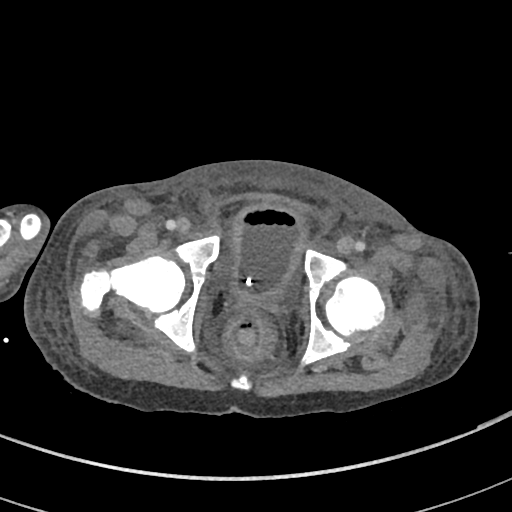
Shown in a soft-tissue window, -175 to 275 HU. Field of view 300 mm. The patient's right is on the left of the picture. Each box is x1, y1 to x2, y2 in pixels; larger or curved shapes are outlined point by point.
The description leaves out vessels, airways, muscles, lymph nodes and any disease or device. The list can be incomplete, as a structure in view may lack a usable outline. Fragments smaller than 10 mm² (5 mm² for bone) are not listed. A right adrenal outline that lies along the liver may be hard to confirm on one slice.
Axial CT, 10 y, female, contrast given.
Anatomy:
Urinary bladder at outline [259, 203, 291, 208, 305, 219, 309, 233, 288, 288, 273, 303, 255, 307, 238, 302, 232, 294, 232, 234, 238, 214, 244, 208]. The rectum is at outline [245, 309, 254, 309, 268, 316, 278, 333, 279, 343, 274, 354, 265, 362, 255, 366, 246, 366, 233, 362, 227, 357, 222, 347, 221, 337, 226, 322, 234, 314]. Uterus and cervix: x1=265 y1=304 x2=279 y2=313. The right femoral head is at outline [153, 255, 174, 260, 184, 272, 185, 288, 181, 299, 173, 308, 163, 313, 152, 313, 113, 290, 103, 296, 100, 306, 94, 311, 89, 311, 82, 305, 80, 283, 85, 271, 93, 268, 111, 270]. Left femoral head: outline [349, 276, 366, 278, 376, 286, 385, 303, 385, 316, 377, 329, 347, 337, 339, 334, 330, 325, 325, 312, 325, 303, 332, 294, 336, 283]. Other bones: x1=1 y1=220 x2=10 y2=245; outline [29, 214, 35, 215, 39, 219, 40, 225, 35, 235, 28, 239, 25, 239, 20, 231, 21, 222, 23, 218]; outline [214, 235, 219, 238, 218, 254, 206, 266, 205, 272, 202, 275, 203, 282, 197, 295, 191, 325, 194, 348, 188, 351, 181, 348, 156, 327, 155, 321, 163, 314, 168, 314, 174, 310, 178, 311, 191, 297, 194, 290, 190, 264, 179, 256, 176, 249, 185, 243]; x1=232 y1=376 x2=249 y2=388; outline [309, 249, 339, 260, 345, 265, 345, 269, 322, 284, 314, 306, 316, 317, 322, 326, 349, 345, 342, 352, 306, 363, 302, 359, 308, 346, 311, 324, 309, 296, 311, 288, 305, 271, 306, 252]. Skin surface: outline [231, 160, 274, 160, 327, 172, 374, 194, 419, 229, 455, 247, 473, 272, 479, 296, 475, 341, 457, 371, 437, 385, 365, 409, 292, 417, 143, 411, 107, 403, 67, 383, 46, 361, 32, 339, 21, 302, 14, 297, 1, 301, 1, 207, 24, 204, 56, 217, 81, 198, 104, 188, 158, 180, 196, 166].